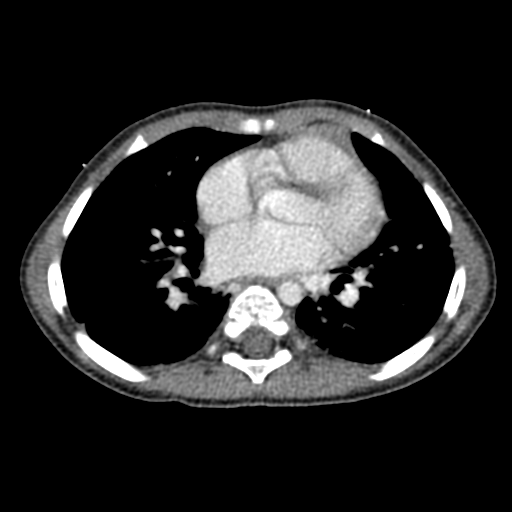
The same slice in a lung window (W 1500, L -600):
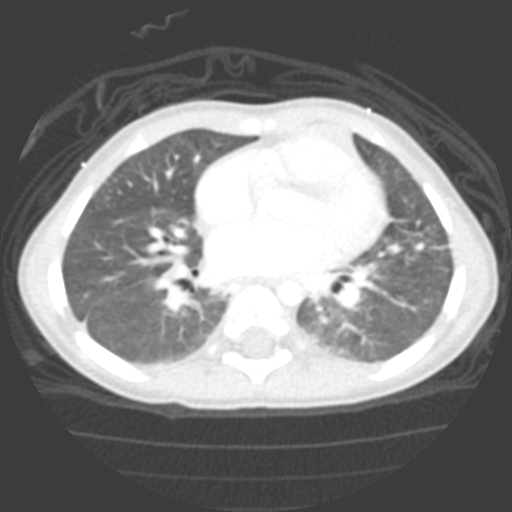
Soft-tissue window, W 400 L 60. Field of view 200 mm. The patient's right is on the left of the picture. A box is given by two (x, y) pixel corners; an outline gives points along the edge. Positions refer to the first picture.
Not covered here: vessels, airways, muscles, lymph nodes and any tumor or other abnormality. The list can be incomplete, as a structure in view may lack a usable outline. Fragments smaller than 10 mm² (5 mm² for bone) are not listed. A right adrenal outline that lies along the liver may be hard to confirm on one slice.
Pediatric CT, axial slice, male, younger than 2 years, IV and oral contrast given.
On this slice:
Spinal canal at outline (252, 327) (263, 328) (267, 330) (272, 337) (272, 344) (269, 352) (261, 357) (251, 357) (247, 355) (240, 345) (242, 335) (246, 330). Right lung: outline (190, 128) (254, 136) (256, 140) (214, 161) (197, 182) (193, 226) (202, 240) (202, 256) (195, 276) (184, 261) (187, 248) (166, 243) (159, 229) (150, 229) (156, 240) (148, 249) (151, 252) (166, 250) (169, 252) (166, 259) (171, 262) (170, 268) (155, 282) (155, 287) (167, 291) (163, 302) (173, 312) (192, 301) (190, 293) (178, 284) (182, 279) (190, 280) (196, 289) (221, 296) (227, 301) (227, 306) (219, 322) (194, 351) (175, 360) (134, 363) (94, 340) (86, 325) (72, 313) (62, 276) (64, 249) (88, 201) (120, 163) (166, 136); 38.6 cm². Left lung: outline (354, 134) (392, 154) (411, 174) (447, 234) (453, 260) (451, 281) (433, 324) (399, 353) (373, 362) (347, 357) (340, 350) (320, 344) (296, 320) (297, 310) (305, 299) (312, 302) (318, 311) (322, 310) (324, 300) (354, 310) (362, 289) (372, 287) (368, 276) (374, 265) (355, 265) (352, 262) (376, 241) (391, 218) (381, 183) (356, 150) (352, 140); 24.3 cm². Heart at outline (305, 132) (318, 134) (337, 144) (365, 173) (381, 208) (382, 221) (377, 232) (353, 255) (331, 267) (277, 277) (241, 274) (215, 285) (201, 285) (196, 279) (205, 257) (205, 225) (197, 202) (197, 188) (202, 177) (212, 166) (232, 154) (275, 146); 32.4 cm². Esophagus: (238, 276)-(268, 286). Bones at (47, 262)-(65, 312); outline (88, 188) (91, 189) (89, 197) (73, 226) (69, 232) (66, 235) (64, 235) (63, 226) (69, 211) (80, 195); outline (78, 333) (84, 334) (96, 344) (125, 362) (144, 376) (145, 379) (140, 381) (131, 381) (112, 373) (101, 366) (86, 354) (81, 348) (76, 339) (76, 335); (127, 135)-(146, 153); outline (280, 350) (286, 350) (291, 356) (290, 359) (268, 372) (260, 383) (255, 383) (247, 373) (229, 363) (226, 363) (223, 360) (224, 355) (229, 353) (237, 354) (245, 360) (267, 360) (272, 358); outline (250, 286) (260, 286) (271, 293) (280, 314) (277, 320) (282, 320) (288, 327) (284, 333) (278, 335) (257, 322) (252, 322) (235, 337) (231, 337) (225, 332) (227, 323) (229, 321) (235, 321) (234, 318) (231, 318) (228, 315) (232, 304) (235, 299); (243, 119)-(259, 131); outline (429, 336) (433, 337) (433, 341) (430, 346) (423, 355) (411, 365) (400, 372) (384, 379) (379, 380) (371, 377) (379, 373) (390, 360); outline (426, 184) (436, 193) (445, 206) (451, 221) (450, 231) (443, 224) (436, 209) (426, 193); (444, 267)-(465, 317). The skin surface is at outline (304, 99) (351, 104) (394, 125) (436, 166) (479, 225) (493, 256) (496, 286) (485, 319) (466, 345) (440, 368) (401, 389) (360, 401) (301, 407) (208, 408) (137, 399) (98, 383) (64, 358) (41, 331) (26, 305) (20, 284) (20, 268) (33, 234) (89, 161) (125, 128) (171, 107) (199, 102) (261, 105).